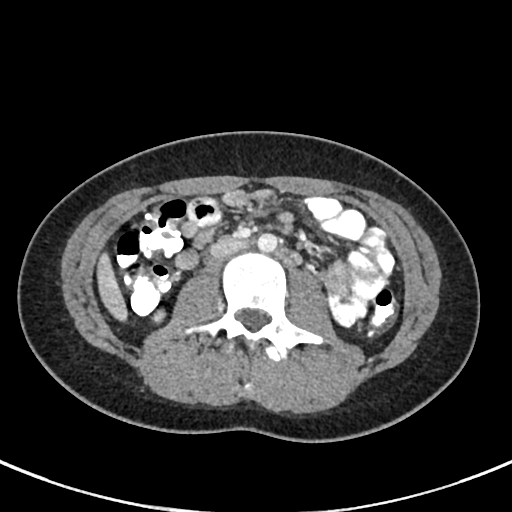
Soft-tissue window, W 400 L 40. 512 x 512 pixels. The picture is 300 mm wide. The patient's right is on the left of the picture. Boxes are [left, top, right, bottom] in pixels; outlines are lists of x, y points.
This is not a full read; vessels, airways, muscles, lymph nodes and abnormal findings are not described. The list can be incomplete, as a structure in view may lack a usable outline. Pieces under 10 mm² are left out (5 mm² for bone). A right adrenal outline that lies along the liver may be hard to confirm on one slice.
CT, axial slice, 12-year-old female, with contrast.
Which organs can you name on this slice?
Liver, small intestine, large intestine and right kidney.
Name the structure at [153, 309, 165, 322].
Right kidney.
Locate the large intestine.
Outline 171,197 184,198 187,207 179,224 183,245 171,259 179,272 179,280 173,292 150,314 139,316 130,309 126,300 114,256 114,239 122,229 155,204; outline 386,287 392,290 393,295 400,304 399,315 396,322 391,328 377,338 370,341 364,334 365,319 373,299 382,289.
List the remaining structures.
- Liver: outline 105,251 107,252 109,263 116,283 127,309 128,316 124,321 116,319 108,311 99,294 97,266 100,257
- Small intestine: outline 236,189 244,189 249,193 259,189 272,189 276,198 268,202 251,202 237,207 230,207 222,203 219,206 221,224 204,252 201,261 193,269 180,270 176,266 175,257 192,242 183,235 180,228 187,215 190,200 201,196 217,198; outline 309,196 330,197 345,208 360,212 368,228 377,226 383,232 394,259 388,282 372,297 365,315 349,326 334,319 322,273 335,260 345,260 347,254 360,244 322,230 304,201
- Skeleton: outline 248,254 265,256 281,266 285,276 286,318 296,327 319,336 322,339 320,343 299,342 287,347 285,356 275,360 266,351 274,345 266,337 254,340 239,334 229,338 227,331 221,327 213,335 206,329 187,331 216,322 227,312 224,270 232,259 with a hole 242,307 263,309 271,315 272,320 259,331 251,333 233,316
- Outer skin contour: outline 243,130 306,134 375,156 418,185 445,212 462,236 475,266 479,288 479,323 475,342 455,378 423,407 401,421 360,437 322,443 289,441 248,431 157,431 121,421 84,403 64,388 31,350 20,324 17,285 28,244 45,216 81,183 133,154 192,136